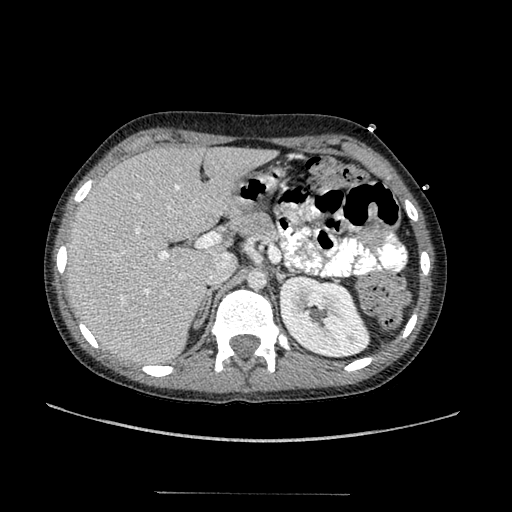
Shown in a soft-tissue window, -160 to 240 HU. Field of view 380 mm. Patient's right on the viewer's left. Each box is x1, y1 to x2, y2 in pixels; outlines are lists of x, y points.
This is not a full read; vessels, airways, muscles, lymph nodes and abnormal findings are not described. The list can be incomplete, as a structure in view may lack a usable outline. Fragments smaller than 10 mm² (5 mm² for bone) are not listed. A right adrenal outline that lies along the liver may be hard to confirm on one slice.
Axial CT, boy, 15 years old, IV and oral contrast given.
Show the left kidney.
Outline [295, 276, 314, 278, 321, 283, 334, 282, 346, 289, 369, 335, 369, 343, 364, 349, 348, 356, 328, 356, 307, 349, 293, 338, 280, 314, 280, 292, 282, 283].
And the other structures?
Liver: outline [166, 146, 269, 149, 277, 153, 231, 183, 228, 189, 230, 209, 212, 226, 165, 246, 165, 253, 177, 247, 196, 250, 218, 247, 224, 266, 207, 284, 189, 324, 182, 351, 161, 363, 135, 365, 107, 353, 78, 319, 64, 284, 67, 243, 78, 208, 101, 178, 139, 153]
Right adrenal gland: outline [220, 284, 221, 285, 212, 291, 211, 307, 207, 318, 199, 327, 193, 329, 195, 321, 200, 319, 204, 315, 202, 312, 200, 315, 197, 317, 196, 316, 207, 292, 214, 286]
Spinal canal: x1=230 y1=333 x2=260 y2=357
Stomach: x1=232 y1=164 x2=287 y2=211
Pancreas: x1=235 y1=212 x2=277 y2=241
Small intestine: outline [373, 180, 387, 184, 399, 203, 401, 221, 396, 235, 408, 254, 405, 267, 400, 271, 374, 268, 347, 277, 323, 277, 288, 269, 272, 214, 272, 204, 280, 191, 295, 182, 302, 182, 310, 192, 318, 192]
Left adrenal gland: x1=273 y1=268 x2=289 y2=282
Large intestine: x1=303 y1=155 x2=370 y2=189; outline [374, 271, 387, 271, 405, 275, 407, 287, 412, 295, 412, 301, 405, 308, 399, 326, 389, 332, 380, 329, 377, 321, 363, 312, 356, 291, 355, 281, 360, 276]
Bones: x1=56 y1=246 x2=66 y2=272; outline [90, 180, 91, 186, 89, 191, 82, 200, 77, 201, 74, 198, 78, 190, 86, 182]; outline [80, 324, 84, 325, 92, 334, 97, 343, 97, 347, 93, 346, 84, 337, 79, 327]; x1=143 y1=365 x2=172 y2=376; outline [238, 290, 256, 293, 269, 303, 272, 321, 278, 329, 277, 335, 282, 335, 286, 339, 288, 348, 283, 346, 277, 337, 275, 338, 273, 344, 275, 362, 274, 370, 271, 372, 265, 358, 255, 354, 261, 342, 260, 338, 249, 333, 239, 333, 230, 338, 228, 343, 233, 355, 222, 361, 221, 370, 215, 369, 218, 344, 212, 329, 218, 308, 227, 295]; outline [368, 357, 371, 358, 371, 361, 362, 368, 350, 371, 345, 369, 345, 367, 352, 362, 358, 359]; x1=403 y1=314 x2=416 y2=337; x1=405 y1=200 x2=417 y2=220; x1=420 y1=252 x2=429 y2=274
Skin surface: outline [158, 112, 321, 114, 367, 126, 376, 133, 423, 189, 439, 224, 445, 248, 445, 291, 439, 315, 424, 345, 402, 371, 387, 383, 351, 397, 299, 403, 212, 405, 170, 401, 131, 391, 95, 375, 74, 356, 56, 327, 44, 282, 44, 255, 54, 210, 74, 175, 112, 133, 136, 118]